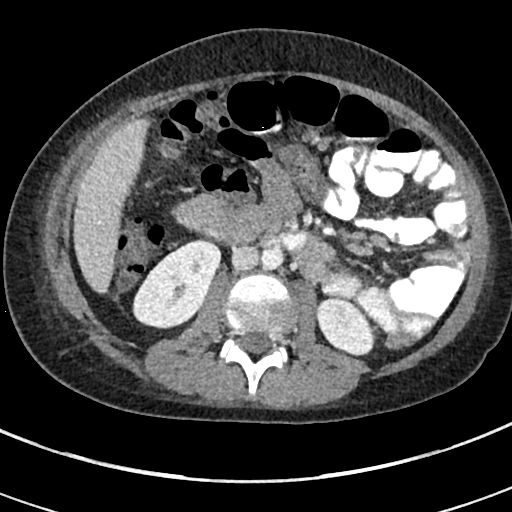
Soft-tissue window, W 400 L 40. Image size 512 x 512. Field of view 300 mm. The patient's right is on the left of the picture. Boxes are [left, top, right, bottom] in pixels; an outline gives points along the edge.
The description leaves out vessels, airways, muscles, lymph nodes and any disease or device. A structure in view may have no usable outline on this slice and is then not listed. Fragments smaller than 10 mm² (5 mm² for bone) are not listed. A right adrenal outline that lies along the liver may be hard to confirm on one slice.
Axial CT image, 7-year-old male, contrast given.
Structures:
Liver: outline 139,118 148,119 143,152 123,205 109,286 100,295 85,281 74,253 72,226 76,196 88,166 104,142 118,128. Large intestine: outline 130,213 147,216 161,222 168,228 169,234 163,251 146,269 136,285 128,292 117,295 111,289 114,262 122,221; outline 214,88 221,93 223,108 232,124 230,127 219,130 207,129 192,141 186,143 175,143 159,137 157,133 158,123 163,114 173,104 191,94; [195, 162, 257, 204]; outline 293,143 303,144 311,151 321,166 327,180 324,194 320,200 313,205 309,205 303,200 292,176 279,154 279,150 283,146; [385, 334, 413, 349]. Right kidney: outline 196,239 207,240 221,251 221,261 198,310 185,322 164,329 139,321 132,312 132,301 143,279 163,257. Gallbladder: [158, 142, 180, 159]. Small intestine at outline 288,74 320,78 364,94 416,131 423,142 436,148 453,168 468,219 468,265 438,320 417,341 406,332 385,332 354,301 325,295 319,285 305,279 298,269 294,255 308,247 310,230 326,240 360,278 380,287 387,287 408,276 411,270 419,269 423,252 440,250 448,244 448,235 442,229 418,244 398,245 378,230 354,225 356,218 398,215 426,217 433,221 433,208 442,201 443,193 414,181 409,172 403,174 398,192 385,198 373,194 360,173 355,179 360,203 347,221 321,209 318,203 328,189 330,157 343,140 333,123 309,127 292,121 273,139 274,155 302,203 301,213 287,227 250,243 231,244 187,229 169,213 174,205 196,193 237,207 262,201 260,172 246,160 223,149 214,134 234,126 225,106 225,93 231,82 270,80. The duodenum is at [259, 230, 308, 252]. Left kidney at [316, 298, 374, 355]. Bones: outline 230,339 247,355 250,361 254,364 275,351 278,351 280,348 283,348 285,350 287,358 285,361 282,362 281,367 274,365 267,367 257,382 255,392 251,393 249,391 248,377 242,365 237,361 226,361 226,359 220,354 224,344; [227, 310, 240, 328]; [230, 275, 287, 304]. Skin surface: outline 245,28 284,28 330,34 363,44 392,58 419,76 444,99 483,151 510,206 510,325 476,371 450,391 404,409 332,423 286,425 152,417 104,405 68,388 38,364 20,339 1,289 1,236 16,190 36,154 82,104 120,76 188,42.